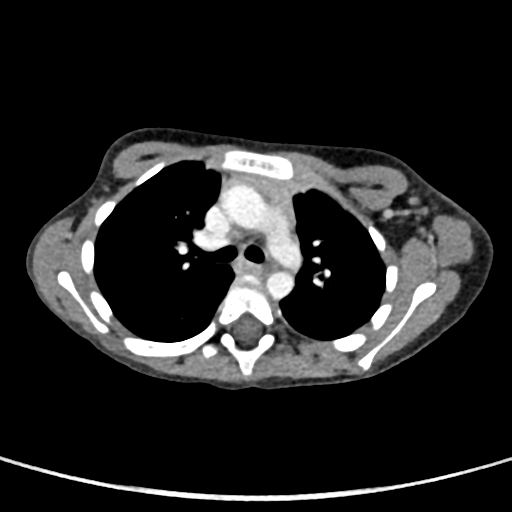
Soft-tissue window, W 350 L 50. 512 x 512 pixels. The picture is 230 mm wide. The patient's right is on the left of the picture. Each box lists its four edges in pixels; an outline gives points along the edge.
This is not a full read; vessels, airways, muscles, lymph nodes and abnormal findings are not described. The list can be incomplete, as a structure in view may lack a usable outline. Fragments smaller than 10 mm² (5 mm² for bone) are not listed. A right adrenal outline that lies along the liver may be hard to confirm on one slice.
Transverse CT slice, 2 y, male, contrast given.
Structures:
[{"structure": "right lung", "location": ["outline (184, 161) (198, 162) (206, 170) (215, 172) (219, 177) (219, 187) (215, 200) (203, 215) (202, 225) (194, 227) (190, 239) (180, 240) (175, 248) (184, 256) (191, 247) (206, 253) (232, 247) (235, 255) (227, 264) (233, 278) (202, 330) (178, 341) (156, 341) (134, 333) (112, 310) (94, 273) (96, 238) (104, 221) (125, 197) (163, 169)"], "area": "about 35.0 cm² on this slice"},
{"structure": "thymus", "location": ["outline (241, 173) (266, 176) (279, 181) (286, 187) (289, 193) (294, 215) (293, 229) (290, 227) (282, 208) (277, 203) (270, 201) (256, 187) (246, 183) (236, 183) (230, 185) (221, 192) (224, 183) (228, 177) (234, 174)"], "area": "about 2.6 cm² on this slice"},
{"structure": "spinal canal", "location": ["left=231, top=313, right=264, bottom=347"]},
{"structure": "esophagus", "location": ["left=244, top=261, right=267, bottom=277"]},
{"structure": "left lung", "location": ["outline (312, 190) (330, 199) (365, 230) (385, 270) (383, 290) (369, 318) (347, 334) (331, 339) (313, 337) (298, 330) (285, 317) (280, 305) (296, 287) (306, 262) (297, 230) (294, 199) with a hole (312, 255) (322, 257) (320, 267) (309, 260) with a hole (324, 266) (332, 271) (332, 275) (320, 289) (311, 283) (311, 275)"], "area": "about 19.9 cm² on this slice"},
{"structure": "skeleton", "location": ["outline (62, 272) (68, 274) (76, 292) (82, 299) (91, 315) (105, 326) (104, 331) (101, 331) (95, 326) (91, 317) (84, 311) (80, 303) (60, 283) (58, 280) (58, 276)", "left=82, top=242, right=93, bottom=270", "left=92, top=293, right=110, bottom=319", "left=96, top=202, right=113, bottom=223", "outline (209, 326) (213, 326) (213, 332) (203, 343) (191, 351) (178, 355) (141, 355) (129, 349) (125, 342) (129, 338) (161, 343) (182, 342) (200, 334)", "left=140, top=165, right=161, bottom=181", "left=204, top=347, right=214, bottom=356", "left=220, top=288, right=271, bottom=323", "outline (225, 335) (229, 335) (232, 338) (234, 347) (240, 352) (249, 352) (254, 350) (260, 343) (261, 339) (266, 335) (269, 335) (272, 338) (272, 342) (256, 358) (250, 371) (246, 373) (242, 370) (239, 361) (235, 355) (223, 343) (222, 338)", "left=224, top=152, right=291, bottom=179", "left=335, top=334, right=363, bottom=351", "outline (425, 283) (433, 284) (435, 287) (434, 291) (413, 308) (403, 325) (374, 353) (370, 364) (365, 368) (363, 367) (360, 364) (360, 361) (374, 350) (398, 326) (405, 315) (410, 310) (412, 299) (416, 289) (420, 285)", "left=370, top=229, right=384, bottom=248", "left=372, top=305, right=390, bottom=327", "left=386, top=267, right=397, bottom=289"]},
{"structure": "outer skin contour", "location": ["outline (151, 127) (180, 128) (273, 142) (361, 147) (389, 154) (411, 167) (482, 225) (492, 247) (491, 266) (483, 287) (465, 313) (438, 338) (395, 366) (363, 379) (277, 389) (226, 389) (170, 381) (131, 369) (97, 349) (48, 309) (30, 279) (27, 256) (38, 231) (89, 185) (110, 147) (130, 132)"]}]